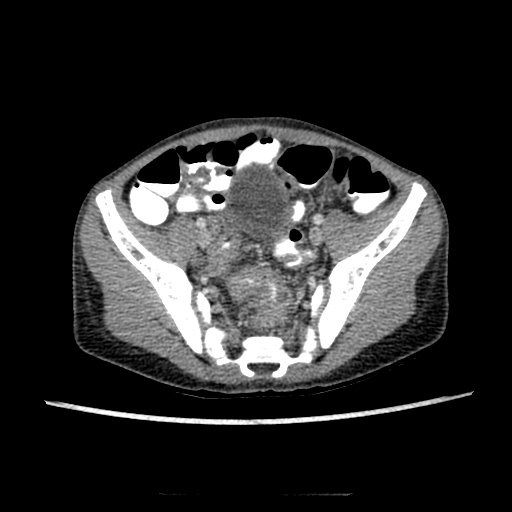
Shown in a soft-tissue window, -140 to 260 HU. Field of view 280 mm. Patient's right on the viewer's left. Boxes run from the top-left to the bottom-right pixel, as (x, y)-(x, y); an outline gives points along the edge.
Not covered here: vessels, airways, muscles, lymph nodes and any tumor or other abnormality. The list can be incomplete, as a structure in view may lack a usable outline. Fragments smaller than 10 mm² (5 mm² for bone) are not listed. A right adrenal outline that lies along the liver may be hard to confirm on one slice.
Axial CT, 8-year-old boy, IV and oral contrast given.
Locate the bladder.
Outline (250, 164) (260, 164) (270, 168) (282, 178) (285, 184) (287, 217) (282, 228) (272, 236) (255, 236) (241, 229) (231, 220) (226, 208) (227, 195) (233, 178) (243, 167).
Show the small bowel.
Outline (265, 136) (274, 136) (279, 139) (281, 146) (276, 157) (269, 164) (255, 162) (244, 164) (231, 178) (227, 186) (224, 207) (218, 211) (207, 210) (204, 206) (204, 193) (210, 178) (233, 166) (247, 146).
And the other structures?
Large bowel: outline (249, 134) (253, 137) (239, 150) (234, 160) (213, 173) (205, 183) (199, 203) (192, 212) (174, 213) (158, 224) (145, 223) (133, 213) (129, 201) (131, 183) (136, 172) (148, 161) (179, 145) (202, 144); (215, 231)-(238, 262); outline (297, 143) (328, 145) (355, 152) (385, 175) (393, 190) (382, 206) (366, 214) (354, 213) (328, 187) (316, 194) (309, 201) (306, 221) (305, 238) (311, 253) (293, 263) (281, 264) (273, 258) (272, 252) (288, 221) (291, 194) (278, 160) (285, 148)
Rectum: outline (250, 269) (271, 270) (285, 283) (289, 293) (288, 310) (284, 321) (279, 325) (258, 330) (249, 329) (236, 313) (228, 291) (228, 282) (236, 272)
Bone: outline (106, 190) (111, 191) (115, 208) (132, 235) (153, 255) (181, 268) (186, 275) (191, 285) (190, 305) (201, 334) (200, 353) (194, 351) (187, 343) (150, 281) (125, 257) (111, 238) (96, 202) (97, 195); (197, 292)-(210, 323); outline (212, 327) (216, 328) (223, 333) (220, 343) (225, 353) (225, 356) (229, 360) (227, 363) (219, 365) (216, 362) (217, 359) (212, 357) (206, 350) (207, 349) (204, 343) (206, 330); outline (309, 328) (314, 332) (314, 340) (316, 343) (315, 347) (309, 352) (311, 354) (311, 359) (309, 362) (295, 362) (288, 365) (285, 373) (281, 376) (274, 377) (272, 375) (272, 373) (280, 366) (278, 362) (251, 361) (246, 366) (254, 374) (252, 376) (247, 376) (241, 372) (239, 365) (235, 361) (246, 349) (243, 345) (245, 340) (251, 337) (262, 336) (279, 338) (283, 342) (280, 348) (289, 357) (297, 358) (305, 351) (303, 346) (307, 340); (311, 285)-(323, 315); outline (414, 182) (420, 184) (426, 194) (408, 230) (396, 246) (369, 272) (333, 341) (327, 347) (322, 347) (318, 324) (330, 298) (329, 277) (332, 270) (338, 262) (363, 249) (383, 231) (405, 203)
Body surface (skin): outline (254, 117) (285, 117) (320, 126) (416, 172) (434, 187) (443, 203) (449, 228) (449, 305) (441, 336) (426, 348) (351, 381) (298, 391) (249, 394) (173, 387) (86, 353) (78, 345) (73, 332) (71, 267) (74, 225) (89, 190) (114, 169) (192, 126) (224, 118)